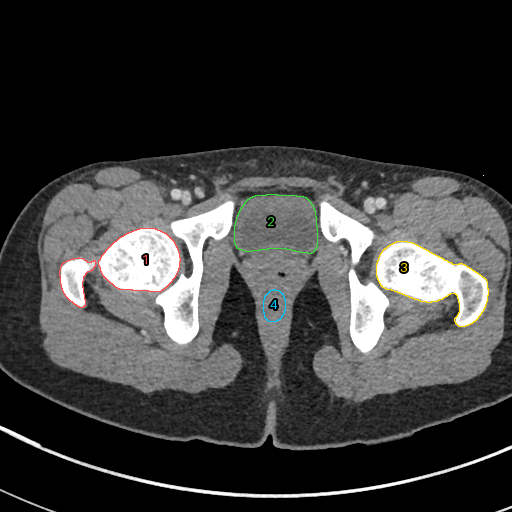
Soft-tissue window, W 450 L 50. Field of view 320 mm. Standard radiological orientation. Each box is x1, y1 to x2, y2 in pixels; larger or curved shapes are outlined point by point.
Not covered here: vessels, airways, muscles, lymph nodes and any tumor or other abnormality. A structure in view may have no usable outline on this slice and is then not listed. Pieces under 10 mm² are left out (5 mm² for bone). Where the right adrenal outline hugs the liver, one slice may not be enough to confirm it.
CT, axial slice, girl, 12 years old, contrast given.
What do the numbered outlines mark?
1: right proximal femur
2: urinary bladder
3: left proximal femur
4: rectum
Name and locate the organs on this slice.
- Urinary bladder: outline [266, 194, 303, 196, 311, 202, 317, 226, 317, 246, 313, 252, 285, 248, 245, 251, 236, 247, 234, 225, 240, 208, 250, 197]
- Rectum: x1=263 y1=289 x2=285 y2=321
- Right proximal femur: outline [79, 257, 83, 258, 88, 262, 95, 260, 96, 263, 93, 269, 88, 271, 83, 277, 82, 286, 85, 299, 85, 305, 83, 307, 77, 306, 65, 296, 61, 288, 59, 275, 60, 266, 63, 262]; outline [139, 228, 155, 228, 166, 233, 178, 249, 180, 257, 178, 271, 161, 291, 119, 289, 100, 271, 98, 260, 105, 250, 119, 237]
- Left proximal femur: outline [396, 241, 412, 242, 453, 264, 462, 263, 484, 277, 488, 295, 478, 318, 465, 326, 455, 323, 459, 303, 454, 293, 437, 301, 426, 302, 382, 287, 376, 276, 376, 263, 382, 250]
- Other bones: outline [227, 201, 233, 203, 228, 232, 219, 239, 209, 235, 201, 249, 203, 268, 197, 302, 198, 331, 188, 342, 181, 344, 168, 335, 164, 326, 164, 310, 156, 303, 156, 298, 171, 287, 181, 274, 188, 278, 193, 271, 193, 262, 187, 244, 173, 232, 171, 224, 208, 212]; outline [324, 201, 339, 212, 354, 219, 371, 231, 373, 235, 371, 243, 362, 252, 359, 259, 355, 263, 352, 261, 352, 249, 349, 241, 346, 238, 342, 237, 336, 241, 331, 241, 324, 235, 320, 224, 321, 204]; x1=348 y1=270 x2=388 y2=352
- Skin surface: outline [243, 146, 309, 148, 368, 160, 448, 170, 474, 178, 510, 200, 510, 401, 393, 441, 299, 452, 269, 444, 227, 447, 199, 441, 160, 441, 135, 435, 59, 407, 27, 391, 1, 372, 1, 241, 38, 192, 56, 178, 96, 162]